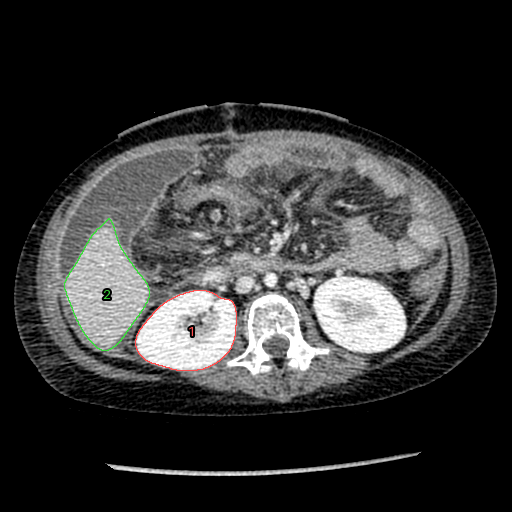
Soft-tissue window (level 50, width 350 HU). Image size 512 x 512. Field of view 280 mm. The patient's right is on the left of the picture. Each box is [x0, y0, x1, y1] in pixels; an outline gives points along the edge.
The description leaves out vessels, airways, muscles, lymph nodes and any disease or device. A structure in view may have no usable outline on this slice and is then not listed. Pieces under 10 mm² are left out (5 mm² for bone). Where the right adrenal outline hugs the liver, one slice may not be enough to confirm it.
Transverse CT slice, 8 y, girl, with intravenous and oral contrast.
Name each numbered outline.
1: right kidney
2: liver
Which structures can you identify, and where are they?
[{"structure": "liver", "location": ["outline 108,218 121,248 147,283 149,297 121,340 112,348 101,350 87,338 78,324 64,282 91,235"]},
{"structure": "pancreas", "location": ["[230, 251, 253, 261]"]},
{"structure": "duodenum", "location": ["outline 258,257 276,257 299,263 316,263 322,261 323,269 311,271 251,272 234,276 214,287 206,287 200,282 200,279 205,271 213,266 235,264"]},
{"structure": "right kidney", "location": ["outline 193,290 206,290 233,302 236,325 229,351 216,363 197,370 176,370 145,360 135,346 139,329 164,302"]},
{"structure": "left kidney", "location": ["outline 339,276 376,281 399,302 405,314 406,330 395,345 374,353 362,353 344,347 324,332 314,309 314,294 322,283"]},
{"structure": "bone", "location": ["outline 270,294 281,296 292,306 297,314 302,339 309,346 328,350 326,353 315,353 308,366 303,370 299,368 299,365 294,367 288,364 292,359 287,356 290,341 285,334 279,333 277,330 261,343 269,358 260,364 260,370 257,373 253,374 243,365 228,364 243,354 249,345 247,326 252,304 262,296"]},
{"structure": "body surface (skin)", "location": ["outline 227,102 288,104 336,114 409,149 456,188 485,234 497,286 495,312 489,331 468,357 435,381 382,401 256,417 187,417 122,411 70,399 46,382 22,345 14,314 18,260 40,210 72,170 129,127 175,110"]}]